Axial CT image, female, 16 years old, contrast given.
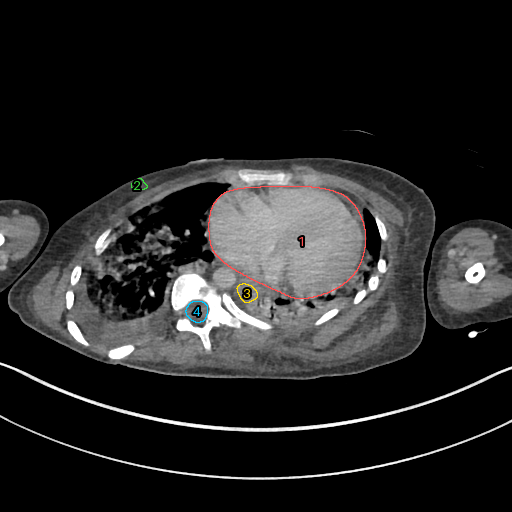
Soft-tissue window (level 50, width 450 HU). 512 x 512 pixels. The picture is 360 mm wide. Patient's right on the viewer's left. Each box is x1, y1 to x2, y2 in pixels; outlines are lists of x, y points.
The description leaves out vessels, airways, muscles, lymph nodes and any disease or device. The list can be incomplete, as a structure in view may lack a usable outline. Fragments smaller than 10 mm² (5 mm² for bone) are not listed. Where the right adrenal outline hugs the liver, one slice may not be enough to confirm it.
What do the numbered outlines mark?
1: heart
2: right breast
3: esophagus
4: spinal canal
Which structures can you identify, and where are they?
| Label | Position |
|---|---|
| Right lung | outline [131, 285, 133, 287, 134, 293, 137, 293, 142, 287, 145, 289, 145, 292, 137, 300, 137, 306, 134, 307, 128, 303, 124, 304, 122, 302, 122, 295, 120, 292, 122, 288]; outline [159, 280, 162, 280, 164, 282, 163, 294, 160, 301, 154, 307, 148, 305, 145, 306, 143, 304, 148, 297, 154, 298, 156, 296, 154, 286]; outline [200, 184, 222, 184, 225, 187, 213, 199, 199, 219, 199, 224, 203, 229, 204, 240, 200, 244, 201, 253, 208, 257, 192, 255, 182, 257, 178, 260, 174, 256, 177, 249, 175, 245, 177, 243, 179, 245, 189, 243, 191, 241, 190, 230, 185, 227, 177, 234, 163, 217, 158, 220, 153, 216, 161, 212, 180, 192] |
| Right breast | x1=131 y1=178 x2=147 y2=191 |
| Spinal canal | x1=185 y1=301 x2=207 y2=322 |
| Heart | outline [260, 186, 325, 188, 343, 194, 355, 205, 365, 229, 365, 247, 357, 270, 346, 282, 321, 295, 294, 298, 243, 275, 214, 253, 208, 231, 213, 203, 226, 191] |
| Esophagus | x1=236 y1=283 x2=257 y2=302 |
| Left lung | x1=364 y1=212 x2=379 y2=255 |
| Left breast | x1=373 y1=181 x2=393 y2=195 |
| Bones | x1=66 y1=292 x2=73 y2=307; outline [69, 322, 72, 322, 76, 325, 86, 342, 85, 344, 78, 341, 70, 333, 68, 329]; x1=71 y1=267 x2=81 y2=283; x1=96 y1=233 x2=106 y2=251; x1=109 y1=345 x2=133 y2=358; outline [185, 274, 196, 274, 205, 282, 206, 285, 200, 289, 202, 294, 212, 290, 220, 297, 226, 295, 242, 311, 266, 323, 268, 327, 263, 329, 244, 321, 238, 326, 224, 323, 215, 325, 209, 330, 209, 347, 206, 348, 196, 333, 181, 330, 177, 327, 180, 320, 186, 319, 194, 327, 201, 328, 206, 324, 209, 312, 209, 306, 203, 299, 192, 299, 178, 309, 173, 306, 172, 289, 175, 282]; x1=241 y1=174 x2=283 y2=182; x1=318 y1=309 x2=337 y2=323; x1=354 y1=291 x2=365 y2=302; x1=369 y1=276 x2=377 y2=289; x1=377 y1=220 x2=385 y2=237; x1=378 y1=260 x2=385 y2=271; x1=466 y1=263 x2=484 y2=283 |
| Skin surface | outline [306, 157, 336, 158, 383, 168, 405, 178, 427, 196, 433, 209, 434, 231, 422, 267, 422, 281, 426, 289, 432, 249, 447, 228, 468, 220, 489, 220, 510, 226, 511, 318, 492, 323, 482, 320, 467, 327, 446, 327, 433, 317, 429, 301, 425, 300, 427, 322, 421, 340, 411, 353, 392, 363, 352, 375, 313, 379, 220, 379, 163, 375, 88, 359, 26, 325, 0, 292, 1, 200, 33, 204, 53, 225, 57, 225, 126, 182, 193, 160] |